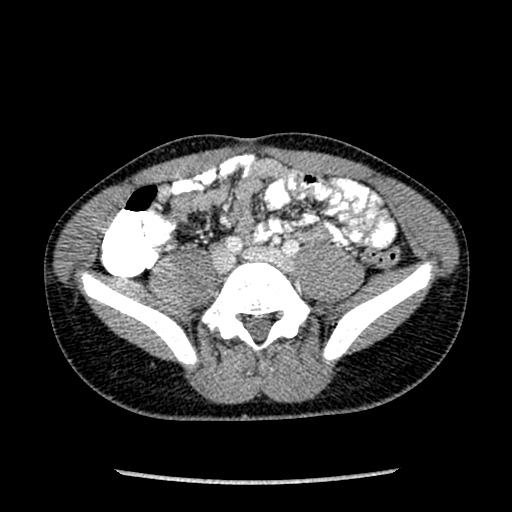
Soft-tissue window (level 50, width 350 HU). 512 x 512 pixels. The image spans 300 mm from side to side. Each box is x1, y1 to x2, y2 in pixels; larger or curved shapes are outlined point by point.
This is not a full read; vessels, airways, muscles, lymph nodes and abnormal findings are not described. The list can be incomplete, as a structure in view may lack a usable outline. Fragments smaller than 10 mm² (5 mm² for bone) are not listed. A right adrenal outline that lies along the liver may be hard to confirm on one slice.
Transverse CT slice, 12-year-old male, IV and oral contrast given.
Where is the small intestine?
Outline [242, 153, 271, 158, 318, 176, 363, 184, 376, 192, 391, 212, 397, 227, 394, 238, 384, 248, 354, 245, 347, 249, 336, 243, 311, 243, 303, 235, 287, 234, 248, 245, 236, 233, 228, 208, 224, 206, 193, 211, 165, 246, 153, 245, 146, 239, 143, 220, 155, 203, 161, 184, 195, 176]; about 52.5 cm² on this slice.
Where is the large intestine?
Outline [149, 183, 159, 184, 159, 192, 143, 216, 141, 225, 146, 241, 158, 247, 160, 255, 150, 268, 146, 266, 136, 275, 130, 277, 114, 275, 107, 269, 102, 259, 102, 241, 126, 197, 136, 187]; x1=359 y1=245 x2=401 y2=267; about 14.6 cm² on this slice.
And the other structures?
Skeleton: outline [86, 274, 118, 293, 169, 318, 185, 335, 195, 354, 195, 360, 192, 363, 181, 361, 169, 346, 146, 324, 91, 297, 86, 292, 82, 280]; outline [261, 264, 268, 264, 278, 270, 309, 311, 293, 336, 280, 335, 268, 344, 265, 342, 269, 332, 284, 315, 283, 312, 275, 310, 260, 314, 237, 313, 235, 318, 249, 334, 255, 345, 253, 347, 238, 335, 223, 337, 219, 328, 211, 327, 203, 320, 203, 316, 236, 268]; outline [425, 264, 429, 266, 429, 278, 424, 287, 415, 291, 370, 322, 340, 355, 332, 359, 325, 356, 324, 350, 332, 334, 340, 320, 348, 312, 397, 285]
Outer skin contour: outline [281, 132, 319, 134, 357, 146, 424, 185, 456, 216, 467, 243, 469, 286, 463, 320, 447, 354, 428, 376, 399, 397, 370, 409, 344, 414, 259, 421, 174, 421, 139, 415, 102, 397, 80, 378, 65, 358, 48, 314, 44, 255, 48, 238, 59, 218, 104, 177, 165, 142, 198, 134, 253, 137]